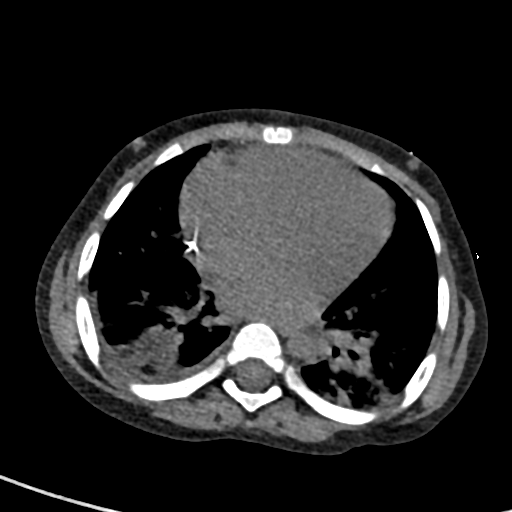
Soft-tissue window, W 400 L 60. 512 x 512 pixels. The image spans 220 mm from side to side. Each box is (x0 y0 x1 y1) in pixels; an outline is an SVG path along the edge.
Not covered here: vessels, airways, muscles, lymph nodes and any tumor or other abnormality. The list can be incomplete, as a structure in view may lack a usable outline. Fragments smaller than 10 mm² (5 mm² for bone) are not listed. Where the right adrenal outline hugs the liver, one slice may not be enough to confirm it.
Pediatric CT, axial slice, 3 y, female.
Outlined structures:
- Right lung: outline M206 145L207 150L181 180L174 201L178 229L169 234L183 246L180 257L197 275L198 281L194 284L197 292L194 295L185 289L182 304L171 298L166 303H157L151 299L149 289L139 287L140 298L123 303L148 308L160 314L161 318L141 323L120 340L110 341L104 333L118 320L105 316L100 303V289L90 285L100 241L114 215L153 170L193 148Z
- Nipple region of the right breast: (132 137 145 152)
- Heart: outline M246 144L291 145L329 156L379 187L393 205V225L381 248L324 307L313 323L267 322L225 314L215 293L204 285L201 274L186 255L188 245L181 226L180 197L187 176L209 152Z
- Spinal canal: (236 358 271 391)
- Esophagus: (276 323 296 335)
- Left lung: (302 363 325 388); outline M377 178L393 183L417 209L431 243L437 277L435 320L429 342L415 370L399 388L387 383L374 363V354L385 346L379 329L331 323L340 318L343 322H352L361 311L355 301L340 313H333L328 319L324 317L345 292L355 288L356 284H363L365 277L376 271L373 264L394 238L398 203Z with a hole M388 279L392 280L394 288L391 294L371 300L363 292L365 289H380Z with a hole M402 345L410 348L398 356L387 352Z
- Nipple region of the left breast: (407 158 420 170)
- Skeleton: outline M81 297L86 301L88 305L96 335L98 345L97 364H95L90 359L82 343L77 326L76 306L78 299Z; (78 233 98 277); outline M128 183L132 184L130 190L118 208L109 217L106 218L104 214L111 201L119 191Z; outline M220 359L223 360V365L219 373L186 396L163 400H151L139 396L132 389L133 385L170 384L191 378L208 370Z; (156 144 181 163); outline M228 379L231 380L240 391L249 394H263L273 386H276L280 390V395L250 411L224 388L223 384Z; outline M258 323L267 326L277 339L280 349V353L277 356L283 362V365L279 371L260 357L248 356L234 363H230L227 359L228 355L234 348V341L241 330L250 324Z; (263 128 291 143); outline M288 366H291L293 368V372L299 379L301 384L319 398L335 406L372 414L373 417L370 420L360 424H349L337 421L321 414L288 384L285 375V371Z; (372 165 382 173); outline M431 354L435 356V365L427 383L419 395L412 402L403 406L402 404L406 398L407 385L421 363Z; outline M417 200H419L425 206L431 217L439 240L440 249L438 252L434 247L422 217V214L418 207L416 201Z; (438 277 449 328)
- Outer skin contour: outline M234 108L296 112L371 132L419 158L442 184L471 251L484 300L488 332L485 352L470 386L455 407L423 435L404 443L363 447L336 455L302 454L233 440L171 439L130 426L92 405L67 382L50 358L36 318V285L52 243L94 180L122 148L154 127L191 114Z